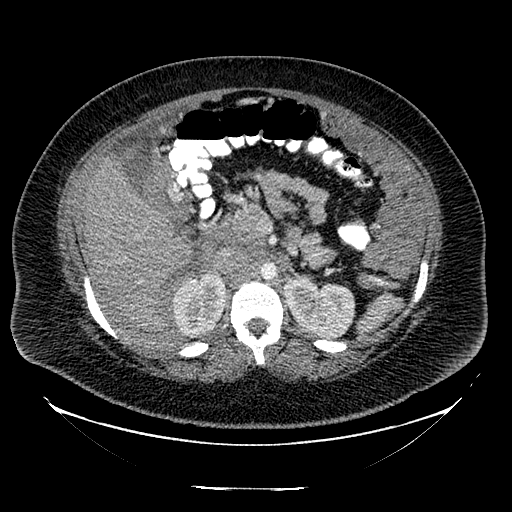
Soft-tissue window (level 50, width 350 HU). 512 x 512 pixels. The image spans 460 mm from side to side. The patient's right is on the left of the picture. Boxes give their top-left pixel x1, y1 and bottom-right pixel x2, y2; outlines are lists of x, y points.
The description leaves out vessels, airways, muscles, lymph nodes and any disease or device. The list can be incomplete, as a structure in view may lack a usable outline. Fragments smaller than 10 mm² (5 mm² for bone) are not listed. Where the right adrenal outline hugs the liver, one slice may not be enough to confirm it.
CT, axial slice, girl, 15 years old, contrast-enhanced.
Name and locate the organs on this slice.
Liver: outline [111, 153, 136, 193, 191, 245, 189, 262, 167, 280, 158, 296, 160, 320, 167, 330, 163, 333, 141, 331, 115, 309, 99, 282, 91, 259, 84, 230, 84, 200, 94, 171]
Large intestine: outline [278, 96, 316, 109, 320, 131, 340, 148, 358, 157, 370, 171, 375, 185, 369, 191, 359, 191, 301, 149, 293, 153, 283, 147, 245, 145, 212, 160, 208, 176, 215, 207, 207, 220, 199, 221, 198, 199, 186, 187, 176, 183, 168, 157, 174, 121, 193, 108, 217, 110]; x1=336 y1=214 x2=370 y2=250; x1=357 y1=270 x2=402 y2=290
Right kidney: outline [209, 272, 219, 275, 224, 283, 224, 308, 211, 329, 197, 337, 189, 337, 178, 328, 174, 320, 172, 298, 183, 282, 194, 276]
Duodenum: outline [228, 212, 230, 212, 232, 215, 231, 230, 233, 235, 237, 239, 245, 244, 254, 243, 263, 246, 264, 249, 258, 256, 253, 258, 241, 249, 231, 245, 223, 245, 211, 250, 206, 250, 200, 245, 200, 238, 207, 232, 217, 228, 221, 224, 223, 216]
Pancreas: x1=233 y1=204 x2=268 y2=242
Small intestine: outline [258, 164, 284, 168, 293, 175, 299, 174, 314, 186, 329, 189, 330, 196, 325, 205, 327, 219, 317, 225, 316, 229, 323, 234, 323, 244, 337, 251, 332, 266, 311, 269, 295, 245, 281, 244, 289, 226, 307, 228, 311, 223, 299, 196, 293, 193, 286, 194, 299, 209, 300, 218, 277, 218, 266, 207, 262, 191, 256, 182, 250, 179, 235, 179, 244, 168]
Spinal canal: x1=247 y1=316 x2=267 y2=334
Left kidney: outline [295, 279, 313, 283, 318, 289, 332, 283, 351, 291, 354, 298, 354, 311, 343, 334, 333, 339, 321, 337, 302, 326, 293, 317, 283, 287, 286, 282]
Spleen: outline [386, 292, 390, 292, 393, 295, 399, 296, 405, 300, 402, 309, 399, 312, 392, 315, 387, 321, 380, 326, 368, 332, 359, 332, 357, 330, 358, 321, 372, 301, 381, 294]
Bones: outline [86, 278, 88, 279, 94, 298, 103, 316, 114, 332, 115, 337, 101, 326, 88, 307, 88, 302, 86, 298, 86, 288, 84, 285]; x1=180 y1=342 x2=207 y2=356; outline [252, 282, 267, 285, 272, 289, 278, 296, 283, 310, 279, 330, 280, 336, 277, 341, 269, 343, 264, 347, 262, 352, 264, 356, 263, 363, 258, 363, 252, 349, 238, 338, 237, 332, 230, 320, 233, 296, 244, 284] with a hole [255, 316, 263, 317, 270, 323, 266, 329, 267, 333, 257, 340, 249, 334, 243, 325]; x1=314 y1=340 x2=346 y2=352; outline [423, 263, 425, 263, 427, 266, 426, 283, 422, 293, 415, 300, 417, 288, 416, 287, 421, 273, 421, 265]
Skin surface: outline [243, 55, 320, 60, 381, 82, 428, 117, 467, 172, 480, 202, 485, 226, 488, 323, 484, 340, 474, 357, 432, 388, 377, 413, 343, 423, 303, 429, 213, 429, 132, 413, 32, 364, 20, 353, 11, 329, 15, 294, 11, 250, 13, 223, 27, 180, 51, 139, 82, 105, 126, 78, 181, 60]